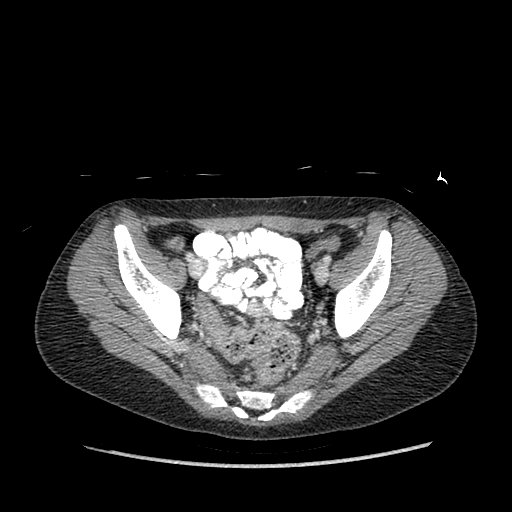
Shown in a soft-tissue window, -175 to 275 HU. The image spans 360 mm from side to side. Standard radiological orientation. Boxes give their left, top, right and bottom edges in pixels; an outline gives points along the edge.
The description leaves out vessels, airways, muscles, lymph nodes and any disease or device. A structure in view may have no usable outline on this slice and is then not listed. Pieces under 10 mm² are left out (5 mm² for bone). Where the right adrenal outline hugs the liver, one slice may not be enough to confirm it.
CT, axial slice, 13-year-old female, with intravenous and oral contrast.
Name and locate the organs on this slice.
[{"structure": "large intestine", "location": ["left=165, top=236, right=183, bottom=250", "outline (198, 295) (207, 298) (224, 322) (230, 326) (248, 326) (255, 323) (257, 320) (248, 315) (248, 309) (253, 304) (261, 305) (273, 319) (287, 326) (297, 336) (300, 344) (297, 360) (292, 365) (274, 357) (229, 362) (212, 345) (200, 322) (196, 309)", "outline (329, 236) (336, 236) (340, 240) (339, 246) (333, 250) (322, 251) (315, 257) (308, 259) (306, 257) (306, 249) (314, 242)"]},
{"structure": "small intestine", "location": ["outline (256, 227) (292, 238) (301, 247) (300, 291) (303, 304) (283, 320) (277, 319) (262, 301) (252, 301) (243, 312) (232, 305) (221, 304) (198, 286) (207, 261) (194, 252) (195, 237) (206, 232) (224, 235) (246, 232)"]},
{"structure": "rectum", "location": ["left=251, top=359, right=287, bottom=384"]},
{"structure": "bones", "location": ["outline (118, 225) (124, 225) (128, 229) (136, 253) (145, 268) (161, 282) (173, 288) (179, 296) (181, 321) (177, 335) (171, 340) (155, 326) (145, 310) (125, 288) (118, 265) (114, 237) (114, 229)", "left=196, top=385, right=226, bottom=407", "left=232, top=407, right=247, bottom=418", "left=237, top=391, right=274, bottom=409", "outline (300, 392) (310, 392) (310, 397) (304, 402) (300, 408) (293, 413) (288, 411) (282, 411) (278, 412) (269, 420) (258, 419) (260, 416) (272, 410) (279, 409) (285, 402)", "outline (382, 230) (386, 230) (392, 238) (391, 269) (386, 292) (360, 328) (351, 335) (342, 337) (335, 326) (336, 296) (367, 267) (374, 255)"]},
{"structure": "skin surface", "location": ["outline (280, 196) (369, 196) (392, 200) (410, 211) (444, 245) (473, 297) (477, 330) (465, 367) (442, 393) (365, 427) (307, 437) (251, 441) (184, 431) (157, 423) (76, 389) (56, 376) (44, 363) (34, 336) (40, 295) (64, 247) (98, 208) (126, 198) (177, 200)"]}]